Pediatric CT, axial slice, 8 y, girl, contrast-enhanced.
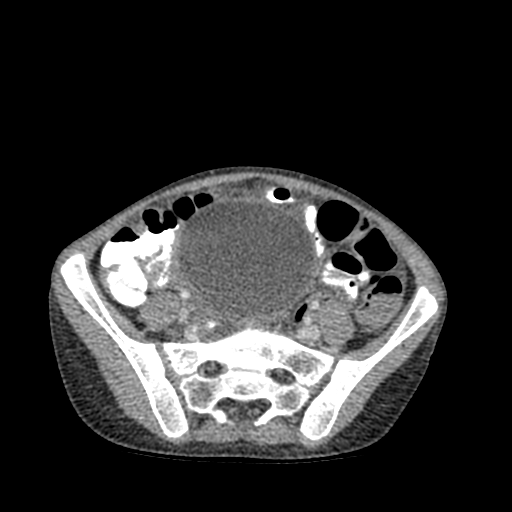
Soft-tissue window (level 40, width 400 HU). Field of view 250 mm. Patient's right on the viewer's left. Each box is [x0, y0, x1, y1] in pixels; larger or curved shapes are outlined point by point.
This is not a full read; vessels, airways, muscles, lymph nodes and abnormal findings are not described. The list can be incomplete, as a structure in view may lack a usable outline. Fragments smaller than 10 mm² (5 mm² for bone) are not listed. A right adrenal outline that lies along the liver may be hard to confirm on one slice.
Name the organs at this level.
Small intestine, large intestine and urinary bladder.
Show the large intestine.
Outline 107,280 139,290 145,293 147,295 147,298 142,304 135,307 122,305 115,301 109,294 106,285; outline 202,190 208,190 213,195 214,200 198,207 183,220 180,220 173,211 170,203 179,196; outline 307,295 310,297 311,302 310,318 303,328 298,331 293,330 287,324 288,314; outline 331,197 348,202 373,220 405,263 408,281 401,305 391,322 377,331 362,331 355,316 356,304 370,278 367,266 349,245 328,242 318,228 318,206.
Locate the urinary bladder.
Outline 230,200 262,202 284,209 303,223 313,239 315,264 309,283 302,295 284,309 241,319 230,318 207,304 176,265 173,245 180,227 202,208.
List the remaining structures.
Small intestine: outline 148,205 166,207 178,222 170,244 171,285 144,290 107,277 100,280 100,257 109,237; outline 269,184 286,185 292,190 299,201 309,204 313,203 315,205 316,210 314,216 314,225 326,244 325,251 320,258 318,258 317,243 314,235 299,214 291,207 273,201 266,196 264,190; outline 337,247 346,248 356,254 367,271 368,277 357,297 353,300 345,297 341,289 324,285 320,282 322,263 328,252
Skeleton: outline 78,253 84,257 90,281 115,324 130,339 140,343 152,343 155,346 164,368 164,377 174,389 186,420 187,430 181,435 172,437 164,433 146,391 126,355 68,287 61,268 70,257; outline 248,329 286,337 331,356 333,361 315,383 300,384 308,391 308,397 297,410 291,414 277,414 265,423 255,424 272,407 272,402 265,397 221,397 211,409 223,413 223,422 209,412 188,407 180,388 184,378 194,374 205,379 218,378 229,368 216,359 206,359 191,373 179,374 171,365 163,345 171,342 209,344 with a hole 274,367 288,369 297,383 281,387 275,384 264,374 267,368; outline 421,287 434,297 437,304 434,313 375,363 358,381 341,404 332,426 325,435 314,440 305,436 300,430 304,415 311,403 330,382 337,363 342,359 362,361 376,353 398,328
Outer skin contour: outline 231,166 279,168 332,184 404,231 426,253 441,277 446,311 426,371 394,424 367,447 330,459 295,463 245,458 160,458 136,453 102,438 86,425 70,402 54,354 48,313 50,278 60,253 86,232 154,192 188,176